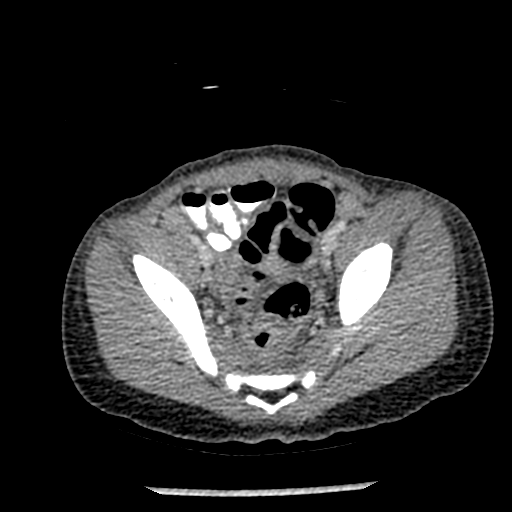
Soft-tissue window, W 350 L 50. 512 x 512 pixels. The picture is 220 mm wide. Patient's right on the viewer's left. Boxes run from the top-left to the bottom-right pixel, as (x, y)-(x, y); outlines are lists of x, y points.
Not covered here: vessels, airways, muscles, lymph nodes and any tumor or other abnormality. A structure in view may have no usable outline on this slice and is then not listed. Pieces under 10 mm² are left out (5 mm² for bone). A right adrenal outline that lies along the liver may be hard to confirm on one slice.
Axial CT, 3 y, girl, IV and oral contrast given.
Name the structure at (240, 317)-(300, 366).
Rectum.
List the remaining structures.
Small intestine: outline (257, 178) (272, 180) (276, 185) (275, 195) (252, 213) (228, 249) (218, 251) (212, 248) (186, 217) (178, 201) (180, 196) (191, 187) (224, 187); 7.8 cm²
Large intestine: outline (301, 180) (327, 185) (338, 203) (336, 220) (325, 230) (319, 243) (310, 285) (311, 316) (306, 322) (299, 322) (267, 312) (240, 313) (232, 305) (234, 290) (244, 276) (236, 244) (259, 209) (272, 201) (286, 185); 18.7 cm²
Bones: outline (137, 254) (170, 272) (193, 296) (205, 330) (207, 345) (216, 363) (216, 374) (213, 375) (198, 365) (181, 334) (146, 293) (133, 263) (133, 257); (226, 374)-(294, 390); (246, 393)-(297, 413); (302, 371)-(315, 387); outline (379, 243) (387, 244) (392, 251) (387, 284) (377, 301) (357, 321) (347, 325) (343, 322) (339, 310) (339, 292) (342, 277) (347, 267) (356, 257) (364, 250)
Skin surface: outline (272, 144) (306, 148) (363, 172) (420, 186) (447, 199) (465, 215) (483, 253) (493, 303) (491, 345) (478, 374) (459, 391) (400, 420) (304, 443) (192, 442) (151, 431) (93, 406) (79, 392) (70, 376) (61, 339) (61, 307) (66, 276) (88, 228) (112, 205) (145, 190) (186, 163) (225, 150)